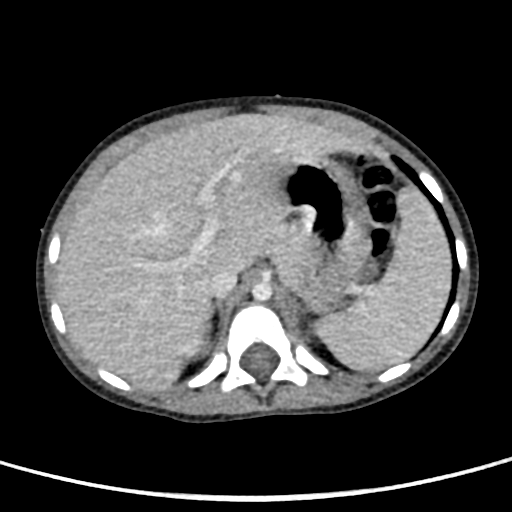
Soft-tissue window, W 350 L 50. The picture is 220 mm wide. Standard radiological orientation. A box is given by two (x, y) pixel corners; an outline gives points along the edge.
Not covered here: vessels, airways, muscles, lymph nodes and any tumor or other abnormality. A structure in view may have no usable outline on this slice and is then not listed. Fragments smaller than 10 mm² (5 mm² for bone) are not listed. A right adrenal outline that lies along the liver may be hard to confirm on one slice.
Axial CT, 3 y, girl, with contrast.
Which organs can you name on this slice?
Liver, right kidney, right adrenal, vertebral canal, pancreas, stomach, left adrenal, spleen, large bowel and left lung.
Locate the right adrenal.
Outline (219, 299) (222, 305) (222, 319) (220, 327) (212, 348) (208, 354) (202, 358) (202, 350) (208, 334) (211, 309) (213, 304).
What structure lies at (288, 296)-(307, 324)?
Left adrenal.
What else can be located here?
Liver: outline (237, 115) (265, 115) (315, 124) (351, 138) (367, 153) (340, 151) (305, 156) (290, 165) (278, 187) (279, 204) (287, 214) (272, 228) (263, 249) (245, 270) (221, 272) (211, 278) (207, 320) (184, 344) (175, 380) (163, 389) (138, 385) (93, 363) (75, 344) (57, 292) (57, 273) (64, 241) (93, 190) (122, 160) (166, 135)
Right kidney: (184, 324)-(206, 363)
Vertebral canal: (242, 345)-(277, 377)
Pancreas: (268, 219)-(306, 293)
Stomach: outline (310, 157) (332, 160) (350, 174) (359, 192) (366, 229) (366, 254) (360, 274) (340, 303) (325, 313) (311, 311) (300, 291) (307, 258) (306, 214) (285, 209) (280, 200) (280, 187) (287, 172) (299, 160)
Spleen: outline (405, 186) (415, 189) (425, 199) (446, 240) (450, 260) (448, 295) (433, 331) (413, 355) (377, 371) (358, 371) (342, 363) (332, 353) (315, 332) (313, 322) (369, 297) (376, 290) (394, 252) (400, 229) (397, 197)
Large bowel: outline (357, 153) (367, 156) (374, 162) (387, 165) (396, 175) (392, 187) (396, 205) (394, 236) (388, 252) (376, 261) (371, 261) (369, 258) (369, 232) (372, 223) (364, 206) (364, 194) (358, 185) (358, 175) (354, 165) (354, 156)
Left lung: (401, 165)-(424, 191)
Bone: (49, 237)-(60, 262); (52, 304)-(64, 331); (100, 370)-(129, 389); outline (217, 354) (223, 354) (226, 357) (225, 368) (207, 383) (200, 386) (190, 386) (189, 382) (207, 368); outline (253, 306) (266, 308) (277, 317) (289, 341) (292, 358) (306, 374) (306, 381) (303, 385) (289, 379) (272, 378) (281, 358) (272, 346) (261, 339) (253, 341) (241, 353) (238, 360) (239, 367) (254, 381) (226, 391) (222, 388) (230, 370) (231, 356) (228, 351) (228, 340) (232, 323) (242, 310); (296, 346)-(327, 374); (379, 363)-(409, 381); (420, 173)-(442, 201); (442, 304)-(458, 333); (456, 240)-(466, 267)
Body surface (skin): outline (244, 94) (307, 96) (364, 110) (406, 136) (439, 168) (453, 188) (475, 241) (477, 296) (461, 340) (449, 357) (424, 379) (386, 399) (343, 413) (273, 415) (229, 423) (186, 423) (129, 409) (97, 395) (65, 367) (53, 349) (42, 323) (37, 297) (37, 252) (48, 213) (67, 180) (100, 141) (138, 116) (180, 102)